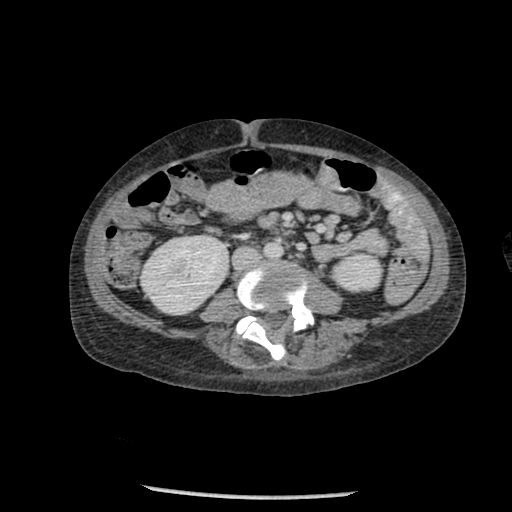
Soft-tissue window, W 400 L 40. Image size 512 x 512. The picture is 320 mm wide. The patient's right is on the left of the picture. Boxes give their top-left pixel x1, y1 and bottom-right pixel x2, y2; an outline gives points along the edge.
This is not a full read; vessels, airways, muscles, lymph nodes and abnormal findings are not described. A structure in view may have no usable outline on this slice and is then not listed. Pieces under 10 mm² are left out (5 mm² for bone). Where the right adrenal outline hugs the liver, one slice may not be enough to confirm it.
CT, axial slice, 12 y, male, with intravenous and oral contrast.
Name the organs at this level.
Large intestine, small intestine, right kidney and left kidney.
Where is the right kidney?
Outline [192, 235, 210, 236, 223, 245, 227, 253, 227, 272, 218, 287, 190, 312, 182, 315, 169, 314, 159, 309, 144, 291, 142, 270, 148, 258, 161, 246, 173, 239].
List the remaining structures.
Large intestine: outline [124, 208, 138, 219, 143, 231, 153, 237, 140, 255, 137, 282, 131, 288, 121, 288, 109, 283, 105, 279, 101, 267, 106, 227, 116, 212]; outline [174, 164, 184, 166, 206, 186, 269, 171, 298, 174, 306, 178, 307, 182, 304, 192, 285, 205, 241, 211, 217, 211, 174, 187, 166, 172, 166, 169]; x1=385 y1=255 x2=421 y2=304
Small intestine: outline [158, 171, 162, 171, 166, 175, 172, 190, 181, 197, 181, 200, 172, 208, 174, 210, 192, 208, 201, 223, 195, 225, 154, 226, 146, 224, 133, 209, 126, 205, 111, 211, 124, 190, 149, 174]; outline [257, 210, 266, 210, 266, 212, 257, 217, 239, 223, 226, 223, 221, 219, 223, 214, 244, 213]; x1=228 y1=148 x2=275 y2=174; outline [326, 155, 363, 162, 379, 171, 399, 190, 423, 224, 431, 243, 431, 262, 426, 276, 423, 265, 409, 253, 381, 257, 357, 250, 328, 261, 314, 258, 311, 246, 344, 242, 371, 227, 380, 228, 392, 245, 399, 242, 396, 231, 388, 223, 384, 204, 370, 195, 357, 195, 363, 211, 356, 216, 319, 208, 304, 209, 296, 204, 307, 192, 311, 178]
Left kidney: x1=332 y1=254 x2=382 y2=291
Skeleton: outline [247, 316, 252, 316, 255, 318, 254, 321, 263, 328, 265, 336, 271, 344, 281, 345, 284, 350, 284, 353, 279, 359, 275, 359, 270, 351, 260, 343, 245, 338, 243, 337, 242, 333, 240, 334, 237, 332, 236, 327, 238, 322]; outline [254, 271, 260, 271, 261, 273, 259, 279, 250, 291, 250, 299, 254, 304, 261, 304, 263, 306, 260, 308, 247, 307, 240, 300, 238, 295, 238, 286, 240, 282, 249, 272]; outline [303, 286, 305, 286, 305, 291, 303, 294, 302, 301, 305, 307, 310, 311, 313, 318, 313, 322, 307, 323, 305, 327, 295, 330, 295, 318, 291, 313, 293, 306, 289, 302, 288, 295, 301, 289]
Outer skin contour: outline [222, 118, 294, 118, 339, 128, 371, 142, 396, 158, 434, 192, 455, 223, 465, 258, 465, 296, 461, 315, 453, 331, 434, 351, 401, 371, 373, 381, 305, 395, 265, 396, 171, 385, 104, 365, 83, 349, 72, 326, 68, 270, 74, 236, 89, 205, 108, 180, 146, 146, 190, 124]; x1=504 y1=240 x2=510 y2=265